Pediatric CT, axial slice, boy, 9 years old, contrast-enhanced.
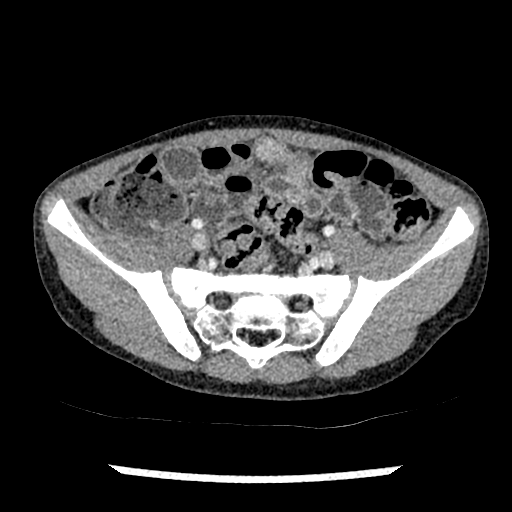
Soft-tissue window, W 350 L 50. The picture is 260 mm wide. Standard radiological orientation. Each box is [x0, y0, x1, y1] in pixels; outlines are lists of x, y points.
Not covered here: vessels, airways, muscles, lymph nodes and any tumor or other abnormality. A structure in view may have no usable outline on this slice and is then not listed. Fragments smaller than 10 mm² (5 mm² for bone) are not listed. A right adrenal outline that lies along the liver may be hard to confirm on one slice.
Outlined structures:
Small bowel at outline 262,136 270,136 291,150 303,150 311,156 326,149 363,150 367,158 359,177 388,199 387,236 382,240 376,239 360,229 354,220 336,217 325,208 309,217 299,205 274,197 259,186 241,213 228,217 216,227 211,228 192,215 190,205 195,191 182,188 168,175 160,159 162,150 176,144 186,144 198,150 232,142 248,144. The large bowel is at outline 149,153 158,158 164,173 184,193 186,213 156,238 140,241 125,237 101,223 92,213 90,200 109,177 127,170; outline 263,193 274,200 283,200 288,205 299,208 304,215 305,229 314,232 318,238 317,247 314,253 307,257 289,251 272,234 267,233 264,239 270,244 274,256 270,263 250,271 241,267 226,269 221,255 213,245 214,237 222,226 244,220 247,207; outline 371,157 379,157 389,161 395,168 395,173 408,179 414,190 426,200 429,206 430,219 428,224 411,239 399,240 392,235 389,197 360,175. The bone is at outline 60,199 63,200 89,242 109,260 128,271 146,273 159,270 161,272 168,295 181,312 186,327 199,350 200,354 196,359 192,360 183,355 168,341 138,291 127,280 87,248 48,222 49,214; outline 175,267 222,277 251,274 280,278 347,275 350,291 334,315 323,317 314,309 311,296 305,293 288,295 284,306 287,311 291,314 312,311 323,323 323,332 309,347 281,351 260,367 252,367 233,350 213,349 202,339 194,326 199,310 185,305 172,287 171,274 with a hole 213,290 226,290 232,299 232,307 218,311 205,305 205,296 with a hole 243,326 275,327 281,331 281,336 266,346 253,347 235,335 236,329; outline 458,207 464,211 473,225 472,233 463,241 424,263 387,292 374,306 349,347 334,362 322,365 316,359 316,355 352,300 358,277 375,282 389,280 409,269 433,247. The body surface (skin) is at outline 241,114 297,116 363,134 452,174 466,183 481,201 487,219 489,250 479,299 467,317 394,380 362,393 302,401 197,393 165,383 102,351 71,329 54,308 42,283 34,251 34,209 44,189 67,170 158,132 204,118.